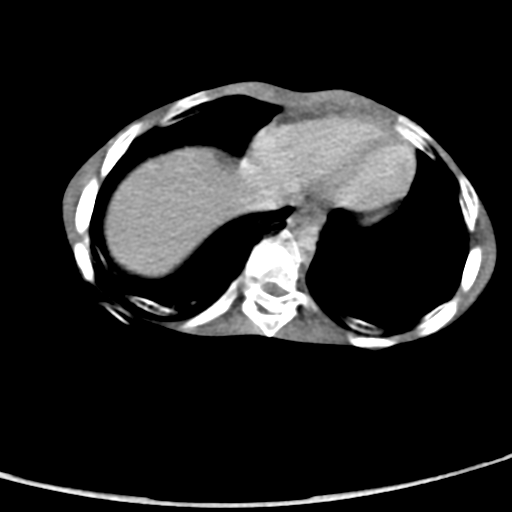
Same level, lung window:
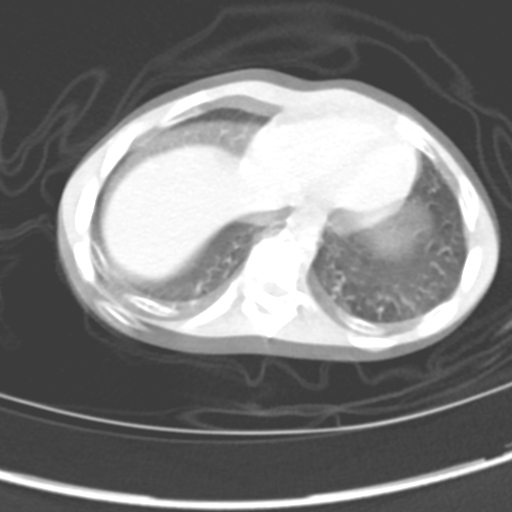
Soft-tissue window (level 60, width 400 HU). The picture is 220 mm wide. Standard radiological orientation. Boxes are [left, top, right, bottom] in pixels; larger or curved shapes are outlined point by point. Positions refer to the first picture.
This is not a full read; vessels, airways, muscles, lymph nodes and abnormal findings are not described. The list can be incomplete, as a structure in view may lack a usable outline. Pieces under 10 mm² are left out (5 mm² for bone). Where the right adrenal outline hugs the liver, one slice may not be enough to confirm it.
Transverse CT slice, 3 y, female, contrast given.
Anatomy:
| Label | Position |
|---|---|
| Right lung | outline 126,155 129,155 127,162 113,177 103,199 103,206 101,209 101,216 99,220 99,229 101,236 100,244 94,238 93,235 93,220 97,199 105,182 117,164; outline 234,221 247,222 259,226 261,230 255,235 240,268 215,291 187,301 163,301 144,294 134,287 135,284 162,282 175,276 196,257 220,229; outline 207,104 216,104 219,106 227,105 242,108 250,112 263,114 266,116 266,120 259,125 244,125 237,132 233,132 229,128 224,127 221,127 216,132 212,132 203,126 168,131 171,127 187,118 200,114 204,110 203,107; area 12.0 cm² |
| Liver | outline 194,147 209,148 223,154 261,191 262,196 217,225 165,273 144,275 126,268 114,258 106,239 106,216 114,195 124,181 148,161; area 23.6 cm² |
| Heart | outline 327,112 371,119 393,130 409,144 415,165 409,186 402,196 368,211 321,207 283,195 258,177 250,164 249,153 261,131 288,118; area 23.7 cm² |
| Vertebral canal | [265, 281, 282, 295] |
| Esophagus | [293, 211, 310, 224] |
| Left lung | outline 420,154 440,169 452,183 457,196 467,254 455,290 448,299 425,313 399,323 371,323 339,308 330,314 314,297 308,283 308,272 322,232 327,227 339,233 349,233 375,230 385,225 399,211 410,192 418,172; area 29.4 cm² |
| Bone | [74, 243, 92, 279]; outline 93,179 95,179 97,183 97,190 89,222 86,228 81,233 76,228 76,209 84,188; outline 137,124 141,125 139,130 111,168 104,175 102,175 101,170 108,150 123,133 132,126; [105, 304, 129, 325]; [132, 297, 173, 315]; [166, 93, 207, 118]; outline 236,281 235,287 231,292 234,295 234,297 225,311 203,323 191,327 185,327 185,325 188,322 215,304; outline 272,245 281,247 297,266 294,288 308,300 306,304 298,303 294,309 295,314 274,334 267,335 248,317 242,305 246,299 245,290 248,287 245,271 250,256 254,251 with a hole 264,281 273,281 289,293 277,298 271,296 260,287; outline 345,316 350,316 368,324 376,326 380,331 377,337 390,340 392,343 379,345 354,344 350,340 351,338 367,338 368,336 362,331 359,331 347,325 342,319; [399, 117, 428, 138]; outline 454,300 456,300 456,309 453,315 435,330 427,333 421,333 422,329 420,326 426,320 426,316 438,307; outline 461,179 465,179 471,185 477,199 477,214 472,229 469,227 466,221 463,206 461,203 461,198 463,197 460,181; [462, 248, 481, 290] |
| Body surface (skin) | outline 243,81 260,81 295,89 353,91 405,114 439,144 483,204 496,244 495,262 487,284 459,317 429,335 384,348 364,349 254,336 196,336 148,322 139,323 144,329 125,327 106,312 76,277 62,248 61,208 72,177 115,133 143,114 187,96 |